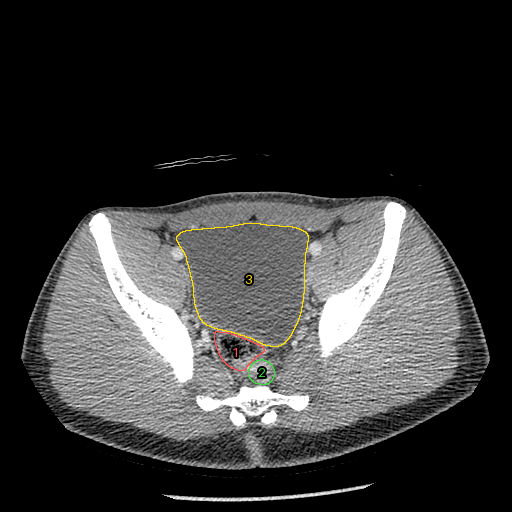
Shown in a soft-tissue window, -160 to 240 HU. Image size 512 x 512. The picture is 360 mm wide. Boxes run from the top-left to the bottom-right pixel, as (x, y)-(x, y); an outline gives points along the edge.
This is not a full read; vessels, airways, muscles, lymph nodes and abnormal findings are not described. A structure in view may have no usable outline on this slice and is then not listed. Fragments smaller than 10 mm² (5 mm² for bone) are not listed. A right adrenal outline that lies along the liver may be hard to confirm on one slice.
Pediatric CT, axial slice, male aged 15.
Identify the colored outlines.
1: large intestine
2: rectum
3: urinary bladder
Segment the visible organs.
- Urinary bladder: outline (243, 223) (292, 226) (308, 235) (301, 312) (289, 338) (278, 346) (265, 345) (206, 325) (195, 308) (186, 257) (176, 236) (185, 230)
- Large intestine: (214, 331)-(264, 370)
- Rectum: (248, 359)-(274, 384)
- Bones: outline (97, 214) (102, 214) (109, 222) (118, 257) (134, 285) (151, 299) (171, 308) (187, 329) (192, 348) (192, 371) (188, 379) (177, 379) (171, 365) (154, 350) (114, 295) (90, 231) (90, 221); outline (258, 386) (264, 386) (272, 393) (280, 394) (282, 396) (306, 396) (307, 404) (303, 409) (296, 410) (285, 403) (274, 403) (268, 405) (259, 413) (257, 412) (258, 409) (262, 408) (268, 403) (263, 400) (258, 401) (251, 399) (247, 403) (247, 408) (252, 412) (252, 414) (247, 413) (239, 406) (235, 406) (233, 408) (245, 419) (241, 425) (237, 425) (230, 418) (230, 413) (233, 409) (230, 405) (223, 404) (213, 409) (205, 410) (196, 400) (198, 397) (204, 397) (222, 401) (227, 398) (235, 397) (243, 387) (255, 388); (262, 411)-(276, 423); outline (391, 202) (402, 206) (405, 216) (390, 276) (355, 333) (340, 346) (333, 348) (328, 355) (324, 355) (319, 325) (326, 300) (330, 295) (355, 284) (375, 261) (384, 233) (384, 211)
- Skin surface: outline (224, 192) (293, 192) (328, 198) (389, 196) (413, 207) (451, 256) (467, 286) (483, 329) (487, 362) (471, 392) (435, 417) (385, 441) (334, 459) (281, 469) (220, 471) (175, 465) (102, 445) (68, 428) (39, 391) (22, 356) (30, 315) (67, 240) (85, 216) (100, 208) (163, 206)